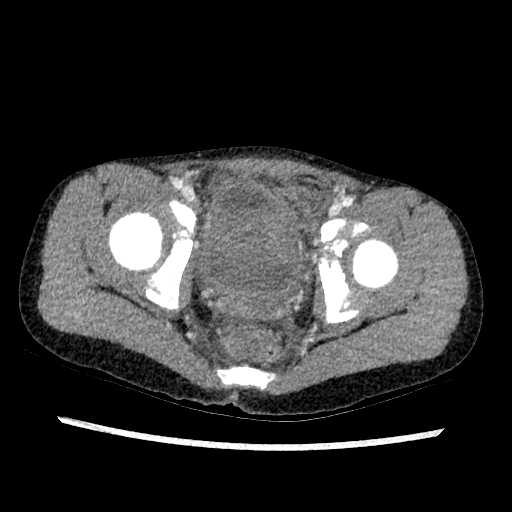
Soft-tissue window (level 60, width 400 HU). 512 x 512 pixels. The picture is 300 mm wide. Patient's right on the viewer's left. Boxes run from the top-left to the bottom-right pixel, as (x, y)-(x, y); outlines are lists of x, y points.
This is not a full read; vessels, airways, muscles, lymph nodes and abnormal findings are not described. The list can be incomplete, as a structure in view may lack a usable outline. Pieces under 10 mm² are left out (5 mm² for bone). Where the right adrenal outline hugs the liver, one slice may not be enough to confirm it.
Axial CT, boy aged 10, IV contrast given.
Structures:
- Urinary bladder: outline (234, 181) (253, 182) (267, 189) (284, 207) (293, 224) (301, 249) (302, 269) (296, 285) (284, 293) (251, 295) (228, 291) (211, 283) (202, 273) (201, 249) (210, 204) (220, 188)
- Rectum: outline (232, 326) (247, 326) (263, 331) (279, 346) (281, 350) (280, 356) (275, 360) (265, 361) (250, 357) (231, 357) (227, 355) (222, 349) (221, 337) (225, 329)
- Right femoral head: outline (134, 213) (143, 213) (151, 216) (156, 220) (160, 229) (159, 255) (151, 265) (142, 268) (130, 268) (121, 264) (111, 248) (110, 238) (112, 228) (119, 220)
- Left femoral head: outline (368, 240) (376, 240) (388, 246) (393, 251) (397, 261) (397, 267) (393, 277) (386, 283) (374, 287) (361, 284) (356, 279) (353, 270) (356, 250) (362, 243)
- Other bones: outline (173, 200) (190, 208) (196, 218) (193, 231) (189, 235) (193, 244) (179, 284) (178, 306) (170, 309) (162, 307) (149, 299) (145, 292) (150, 286) (148, 281) (152, 274) (166, 260) (171, 253) (174, 242) (180, 238) (178, 232) (186, 229) (176, 219) (171, 210) (169, 204); outline (244, 366) (268, 374) (273, 374) (274, 377) (266, 384) (264, 388) (261, 388) (259, 386) (252, 384) (225, 384) (218, 375) (218, 370) (228, 370) (233, 367); outline (324, 257) (329, 261) (334, 259) (337, 260) (345, 276) (344, 281) (349, 290) (346, 299) (349, 304) (345, 308) (342, 306) (339, 311) (358, 311) (348, 320) (340, 322) (328, 322) (326, 320) (325, 298) (318, 269) (318, 265) (321, 263) (321, 258); outline (333, 219) (342, 219) (345, 221) (345, 224) (337, 231) (337, 233) (332, 239) (323, 242) (321, 241) (321, 227) (323, 224); (330, 239)-(347, 256); (352, 222)-(368, 236)
- Skin surface: outline (238, 146) (273, 146) (313, 154) (412, 186) (450, 209) (471, 242) (483, 296) (479, 332) (464, 359) (435, 379) (349, 407) (311, 415) (276, 417) (252, 415) (231, 407) (199, 405) (148, 391) (69, 363) (36, 341) (20, 312) (20, 271) (40, 210) (60, 182) (80, 170) (111, 160)